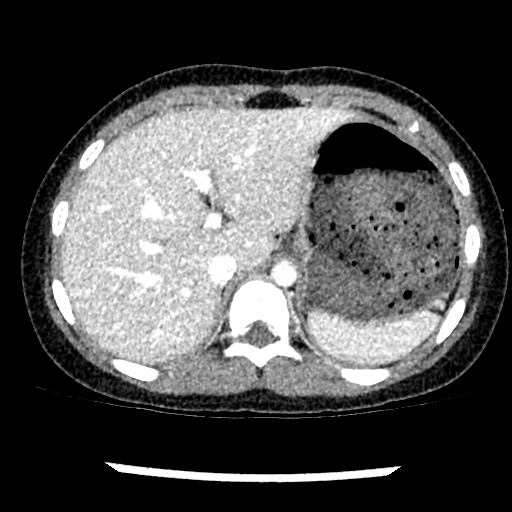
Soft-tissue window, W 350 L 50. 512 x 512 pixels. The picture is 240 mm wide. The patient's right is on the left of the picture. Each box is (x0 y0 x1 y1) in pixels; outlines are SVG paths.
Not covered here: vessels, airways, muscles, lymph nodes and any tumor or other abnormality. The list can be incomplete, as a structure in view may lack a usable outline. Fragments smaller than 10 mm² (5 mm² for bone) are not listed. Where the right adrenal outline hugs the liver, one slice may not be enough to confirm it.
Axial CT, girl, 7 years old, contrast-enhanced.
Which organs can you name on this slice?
Spinal canal, liver, spleen and stomach.
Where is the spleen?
Outline M312 311L350 326L366 329L386 328L412 320L426 312H432L440 319L426 339L411 352L387 363L366 365L342 361L325 352L317 344L308 326V316Z.
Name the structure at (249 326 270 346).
Spinal canal.
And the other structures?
Liver: outline M194 107H338L361 116L335 124L314 142L307 157L294 220L273 236L260 266L234 275L220 286L204 337L186 351L162 359H132L98 342L74 309L63 271L68 222L88 173L118 138L155 114Z
Stomach: outline M358 119L381 124L399 133L438 164L456 192L463 226L462 264L453 287L431 307L379 327L351 325L317 309L303 311L300 303L302 273L294 248L311 152L331 129Z
Bones: (52 202 67 234); outline M55 281H58L65 289L73 315L72 321H68L64 317L56 303L52 290V286Z; (80 141 103 167); outline M116 360H126L151 368L156 371L157 375L151 380H143L132 377L123 373L116 367L114 363Z; outline M257 282L275 286L285 298L289 315L287 341L298 357L276 355L262 365H257L243 355L226 353L234 343L262 348L279 339L260 319L250 323L243 333L232 334L230 309L234 297L247 285Z; outline M344 369L385 370L387 372V375L382 380L376 383L370 385H361L346 379L342 374V371Z; (412 125 417 130); outline M460 300L464 304L461 317L451 332L442 340L439 341L437 337L444 320L454 304Z; (449 163 469 194); (465 226 479 262)
Skin surface: outline M195 64H237L261 68L337 66L360 70L416 92L457 130L487 173L510 235V289L487 343L461 375L430 393L377 407L287 416L178 411L119 401L82 386L53 362L32 326L22 287V242L36 192L63 147L106 103L151 76Z